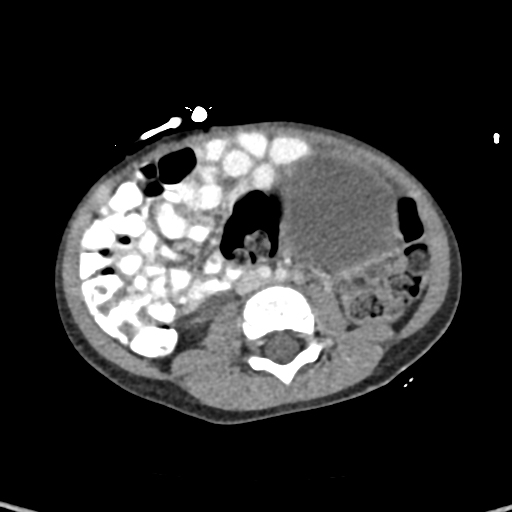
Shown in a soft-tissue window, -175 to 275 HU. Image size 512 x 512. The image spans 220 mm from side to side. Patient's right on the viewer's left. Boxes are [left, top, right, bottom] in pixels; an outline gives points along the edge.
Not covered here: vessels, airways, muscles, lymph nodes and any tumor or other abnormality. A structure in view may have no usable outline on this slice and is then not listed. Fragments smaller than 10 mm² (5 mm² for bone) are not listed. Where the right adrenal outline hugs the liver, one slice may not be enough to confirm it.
Axial CT, girl aged 2, contrast given.
Anatomy:
| Structure | Location |
|---|---|
| Small intestine | outline 255,129 289,134 309,142 313,148 307,155 285,166 277,185 251,186 237,192 225,206 204,244 191,241 170,244 195,269 199,269 215,250 225,264 240,270 242,274 223,294 186,304 154,299 148,290 126,285 116,264 117,249 114,246 83,245 90,222 127,177 146,203 161,200 166,195 167,186 158,168 159,154 197,140 |
| Large intestine | outline 101,247 114,249 112,263 125,289 146,292 151,302 166,302 174,307 178,336 171,353 157,357 139,355 112,339 91,315 80,283 80,255 83,249; [132, 158, 165, 200]; outline 273,188 279,189 284,207 278,236 280,248 278,257 252,266 229,263 216,247 216,237 224,214 242,192; outline 403,193 417,198 431,246 432,262 425,290 401,317 391,323 352,323 341,307 332,274 371,264 387,251 396,237 396,204 398,196 |
| Urinary bladder | outline 320,150 336,152 367,164 395,189 391,241 375,259 350,269 325,270 301,264 284,250 280,242 287,212 282,192 285,171 |
| Bones | outline 276,287 288,287 303,296 314,317 313,331 308,334 290,328 274,329 255,339 250,339 244,333 242,327 245,321 244,310 254,295 263,290; outline 312,342 322,345 317,357 313,361 307,362 300,366 289,383 283,382 269,371 264,369 254,369 248,361 253,356 267,358 276,364 285,365 291,362 |
| Skin surface | outline 274,120 306,122 349,134 382,150 412,173 437,203 455,236 461,264 460,293 455,312 441,336 422,356 387,383 362,395 314,409 242,423 215,423 131,393 85,360 68,337 58,310 56,257 66,224 82,197 107,171 137,150 191,122 235,124 |